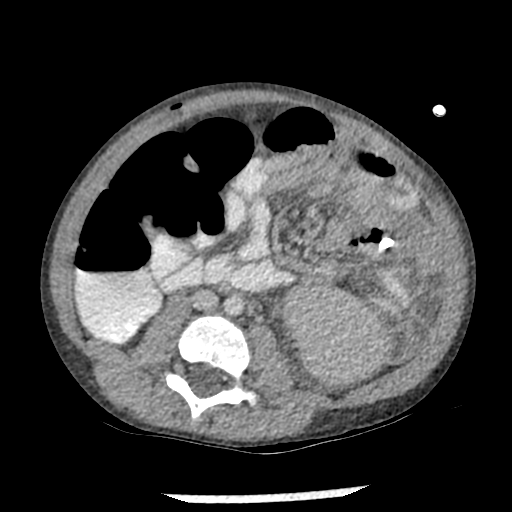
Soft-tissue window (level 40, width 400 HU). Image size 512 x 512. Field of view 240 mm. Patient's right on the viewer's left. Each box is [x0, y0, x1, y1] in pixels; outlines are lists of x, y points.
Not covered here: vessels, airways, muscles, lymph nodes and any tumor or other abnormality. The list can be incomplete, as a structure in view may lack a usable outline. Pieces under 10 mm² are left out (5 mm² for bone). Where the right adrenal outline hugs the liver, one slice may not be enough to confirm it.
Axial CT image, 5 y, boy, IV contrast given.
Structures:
The large intestine is at outline 251,112 261,114 263,121 254,131 257,144 252,159 225,188 224,229 213,236 198,234 188,239 157,235 152,240 149,270 162,295 158,310 124,343 107,343 91,335 82,325 76,310 73,264 84,219 110,176 139,144 157,132 180,130 210,116 241,119; outline 301,283 341,288 362,300 384,320 393,334 394,346 389,359 376,373 351,385 333,385 317,380 307,371 292,343 282,313 286,293. Small intestine at outline 295,106 319,110 382,155 415,191 422,211 438,231 446,266 445,299 431,336 405,362 389,362 396,347 390,324 345,283 364,257 317,251 310,245 330,223 333,206 298,191 276,193 267,200 271,211 267,229 269,257 277,266 294,275 291,282 258,291 247,291 226,283 205,283 165,293 152,272 156,238 186,241 199,236 212,238 226,230 227,187 254,159 262,130 269,120 280,111 with a hole 314,147 321,151 317,157 289,171 268,174 261,169 261,162 268,156. The liver is at outline 310,149 318,150 317,154 294,167 269,172 263,169 263,163 268,158 301,152. Skeleton: outline 168,374 174,374 182,378 187,383 194,395 200,399 208,398 224,390 230,390 237,387 246,393 250,392 254,397 253,402 252,403 248,399 242,399 237,404 228,402 217,403 207,407 198,416 193,418 191,409 185,398 167,384 166,377; outline 207,316 221,317 241,332 247,346 249,360 238,377 208,361 189,361 182,357 178,346 182,334 192,322. Outer skin contour: outline 229,82 287,86 364,115 427,162 447,185 463,214 475,258 475,291 467,329 452,362 435,386 416,404 391,419 333,437 242,449 161,437 131,426 101,407 73,377 54,346 42,309 41,266 50,227 71,185 96,152 144,111 188,90.